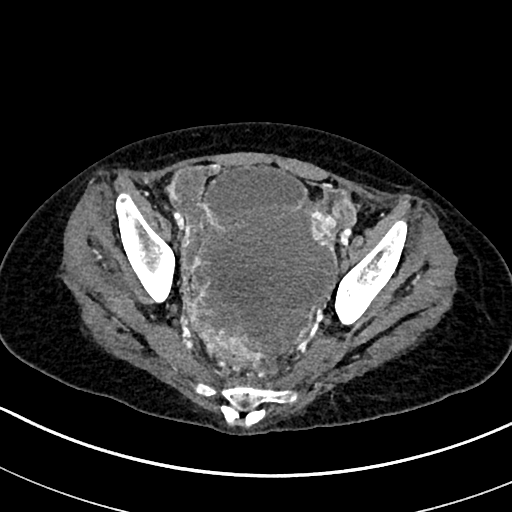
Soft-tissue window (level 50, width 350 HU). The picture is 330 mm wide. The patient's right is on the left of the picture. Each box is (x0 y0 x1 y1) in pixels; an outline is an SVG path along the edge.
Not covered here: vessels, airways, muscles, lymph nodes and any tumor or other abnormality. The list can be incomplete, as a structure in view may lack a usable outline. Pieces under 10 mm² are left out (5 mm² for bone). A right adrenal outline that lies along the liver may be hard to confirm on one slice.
CT, axial slice, girl aged 11, with contrast.
Anatomy:
| Structure | Location |
|---|---|
| Uterus and cervix | outline M274 207L317 208L333 216L336 221L331 241L336 262L333 288L305 334L284 354L262 357L234 345H210L195 332L186 307L182 283L184 243L199 230L231 224Z |
| Urinary bladder | outline M251 166L281 170L294 177L305 190L304 205L267 206L229 223H219L210 214L204 202L209 185L225 172Z |
| Rectum | (213 347 254 365) |
| Gonad (ovary) | (341 260 349 273) |
| Skeleton | outline M121 194L130 197L146 223L173 253L174 269L171 285L167 296L160 302H157L147 292L124 249L116 211V201Z; (197 384 214 395); outline M237 387L252 388L255 390H270L273 392L289 390L295 396V399L286 403L261 400L253 409L256 411L262 409L265 413L256 422L248 425L246 424L247 414L244 412H240L236 418L229 422L221 409L222 406L228 407L230 405V400L223 394V391Z; outline M398 221L405 224L406 234L394 271L362 314L350 324L343 323L335 308L340 282Z |
| Outer skin contour | outline M232 122L295 124L343 136L387 156L440 194L487 238L510 266V357L473 389L405 413L334 427L229 437L204 427L147 415L110 399L71 388L29 367L1 345V255L48 198L83 170L132 142L183 128Z |